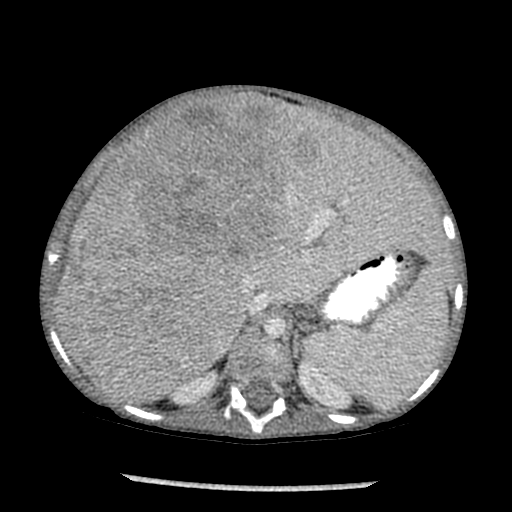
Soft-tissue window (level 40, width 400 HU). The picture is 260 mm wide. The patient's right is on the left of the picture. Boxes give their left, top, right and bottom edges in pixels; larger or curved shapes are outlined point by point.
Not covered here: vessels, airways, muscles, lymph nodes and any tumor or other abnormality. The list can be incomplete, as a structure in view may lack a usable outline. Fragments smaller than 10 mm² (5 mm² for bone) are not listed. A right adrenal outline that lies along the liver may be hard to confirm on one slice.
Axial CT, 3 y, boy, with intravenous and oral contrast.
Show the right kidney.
Outline (213, 370) (217, 371) (217, 380) (213, 391) (209, 395) (197, 401) (185, 404) (176, 403) (170, 399) (170, 394) (181, 385) (193, 378).
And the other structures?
Liver: outline (238, 92) (260, 93) (346, 122) (374, 137) (400, 159) (426, 187) (438, 210) (453, 265) (454, 291) (450, 293) (441, 267) (430, 257) (406, 247) (383, 249) (349, 266) (315, 299) (272, 304) (254, 311) (241, 323) (213, 363) (173, 388) (144, 401) (119, 397) (87, 374) (66, 343) (58, 322) (57, 293) (75, 220) (100, 174) (138, 130) (188, 100)
Spinal canal: left=244, top=378, right=275, bottom=408
Left kidney: outline (303, 361) (342, 387) (351, 396) (351, 402) (345, 407) (338, 408) (326, 406) (314, 398) (301, 385) (299, 381) (299, 366)
Spleen: outline (428, 263) (439, 272) (449, 301) (448, 325) (441, 351) (424, 377) (402, 399) (383, 407) (370, 407) (309, 355) (305, 338) (321, 324) (370, 325) (409, 288)
Stomach: outline (395, 250) (408, 251) (419, 260) (414, 278) (395, 299) (358, 325) (331, 323) (320, 318) (320, 301) (335, 279) (370, 258)
Bones: left=50, top=255, right=56, bottom=260; outline (52, 332) (54, 332) (57, 337) (60, 346) (63, 349) (68, 360) (67, 361) (65, 361) (56, 347) (52, 339); left=126, top=406, right=160, bottom=419; outline (232, 388) (236, 388) (245, 400) (243, 410) (248, 412) (256, 420) (259, 420) (271, 413) (273, 411) (274, 403) (279, 399) (283, 400) (284, 409) (280, 414) (275, 415) (267, 420) (262, 425) (261, 430) (259, 432) (254, 431) (252, 428) (252, 424) (248, 418) (238, 407) (236, 408) (231, 404); left=330, top=414, right=354, bottom=423; outline (435, 370) (437, 370) (437, 375) (434, 380) (419, 395) (413, 399) (410, 399) (424, 381); left=444, top=217, right=454, bottom=238; left=455, top=285, right=462, bottom=307
Skin surface: outline (233, 84) (268, 86) (306, 94) (374, 120) (396, 134) (420, 156) (447, 199) (465, 257) (467, 299) (463, 326) (453, 357) (440, 380) (417, 405) (393, 420) (356, 431) (274, 439) (241, 439) (162, 429) (122, 418) (88, 399) (66, 377) (50, 351) (39, 308) (42, 259) (58, 213) (82, 172) (118, 131) (152, 106) (189, 90)